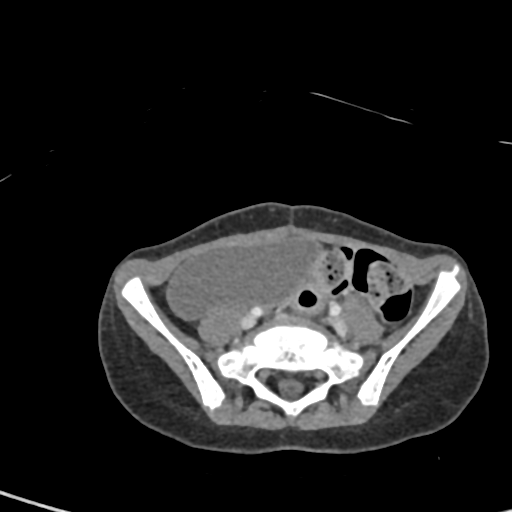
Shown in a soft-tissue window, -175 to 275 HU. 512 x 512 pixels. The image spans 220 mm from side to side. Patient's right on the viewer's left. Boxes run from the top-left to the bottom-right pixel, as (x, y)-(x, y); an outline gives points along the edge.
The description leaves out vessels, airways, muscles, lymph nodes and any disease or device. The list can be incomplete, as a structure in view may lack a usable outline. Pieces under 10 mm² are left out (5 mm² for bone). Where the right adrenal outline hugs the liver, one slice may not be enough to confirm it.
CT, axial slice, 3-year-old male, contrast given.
Anatomy:
[{"structure": "large intestine", "location": ["outline (338, 244) (369, 246) (397, 263) (414, 289) (408, 318) (396, 324) (385, 323) (368, 299) (354, 290) (331, 298) (321, 314) (314, 318) (291, 306) (292, 294) (315, 267) (321, 253)"]},
{"structure": "urinary bladder", "location": ["outline (292, 238) (314, 240) (319, 254) (310, 271) (279, 303) (262, 306) (239, 300) (195, 320) (180, 318) (170, 309) (166, 299) (167, 284) (175, 271) (198, 252) (217, 246) (251, 245)"]},
{"structure": "bones", "location": ["outline (135, 277) (139, 278) (150, 303) (167, 330) (199, 358) (221, 389) (224, 396) (218, 406) (211, 409) (204, 404) (194, 375) (183, 356) (176, 347) (122, 295) (124, 286)", "outline (276, 326) (299, 326) (314, 330) (325, 337) (327, 349) (337, 345) (357, 354) (362, 359) (357, 374) (331, 384) (322, 399) (308, 404) (295, 415) (259, 397) (250, 385) (223, 375) (218, 365) (222, 355) (232, 351) (241, 352) (246, 346) (254, 344) (254, 338) (259, 333) with a hole (260, 367) (290, 370) (319, 368) (330, 377) (301, 399) (290, 403) (271, 393) (253, 376)", "outline (455, 266) (457, 266) (458, 271) (454, 277) (459, 284) (459, 289) (399, 351) (385, 376) (377, 403) (374, 405) (362, 403) (358, 397) (358, 393) (381, 357) (402, 340) (417, 322) (434, 291) (440, 272) (450, 272)"]},
{"structure": "skin surface", "location": ["outline (261, 203) (303, 204) (336, 210) (400, 236) (444, 246) (463, 260) (483, 305) (488, 360) (477, 391) (455, 419) (432, 433) (369, 452) (322, 454) (278, 451) (240, 455) (177, 442) (141, 423) (122, 405) (108, 382) (98, 345) (100, 307) (116, 267) (139, 249) (173, 238) (219, 215)"]}]